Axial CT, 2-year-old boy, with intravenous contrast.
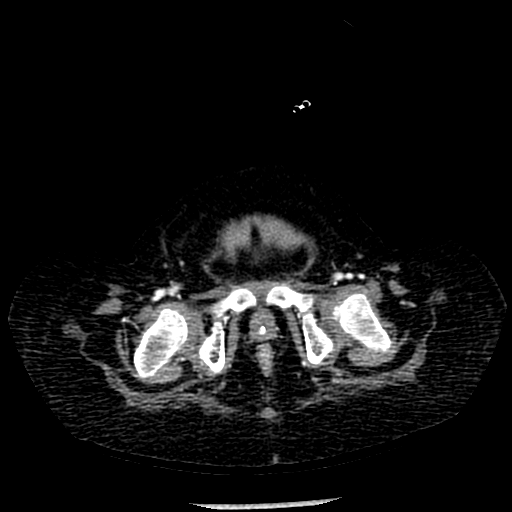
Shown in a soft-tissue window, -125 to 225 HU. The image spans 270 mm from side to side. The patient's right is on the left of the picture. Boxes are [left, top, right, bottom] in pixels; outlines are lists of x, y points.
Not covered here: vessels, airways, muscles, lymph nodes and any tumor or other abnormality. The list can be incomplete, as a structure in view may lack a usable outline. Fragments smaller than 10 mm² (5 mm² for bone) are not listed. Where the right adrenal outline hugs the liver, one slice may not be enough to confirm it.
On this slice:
Right proximal femur: outline 163,308 175,310 182,315 187,326 187,336 173,354 171,360 162,365 151,376 140,378 133,363 134,352 141,343 144,334 156,321 158,313
Prostate: outline 258,310 268,311 273,315 275,321 275,334 273,337 269,339 255,342 252,341 249,337 249,320 251,315
Urinary bladder: [250, 248, 269, 263]
Rectum: outline 264,342 268,342 273,349 272,367 270,374 267,377 262,373 258,365 255,353 256,347
Left femoral head: outline 354,293 364,294 367,298 377,320 392,341 392,345 389,349 365,348 344,332 340,325 331,318 333,306 341,303 346,297
Other bones: outline 216,322 218,322 221,325 221,329 223,332 224,365 219,371 215,372 200,357 199,352 205,340 212,334 212,328; outline 238,289 245,289 249,291 255,298 255,302 237,311 232,318 229,318 223,314 218,315 216,310 221,303 232,292; outline 277,286 285,286 303,296 308,295 313,300 311,307 305,311 301,311 295,304 291,304 287,307 282,307 274,302 267,301 268,294 273,288; outline 307,314 311,314 315,325 331,341 332,344 331,350 318,363 312,363 307,358 306,342 302,324 303,317
Outer skin contour: outline 268,163 300,168 320,178 343,195 390,244 420,237 446,238 468,248 485,264 502,293 504,312 489,359 467,399 445,421 395,441 328,459 272,467 209,467 162,461 106,449 75,435 35,385 12,332 10,306 25,275 47,256 67,248 90,247 124,254 144,229 197,181 224,170